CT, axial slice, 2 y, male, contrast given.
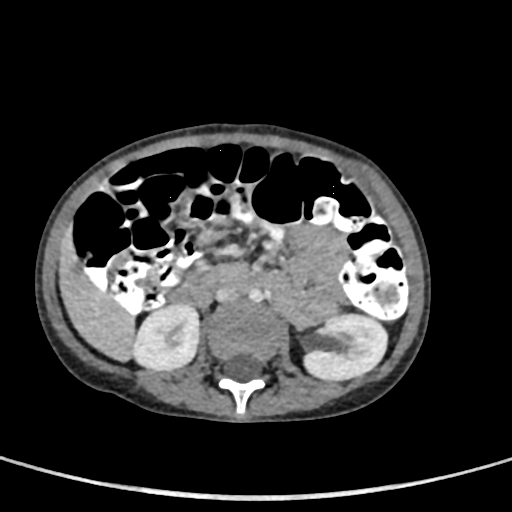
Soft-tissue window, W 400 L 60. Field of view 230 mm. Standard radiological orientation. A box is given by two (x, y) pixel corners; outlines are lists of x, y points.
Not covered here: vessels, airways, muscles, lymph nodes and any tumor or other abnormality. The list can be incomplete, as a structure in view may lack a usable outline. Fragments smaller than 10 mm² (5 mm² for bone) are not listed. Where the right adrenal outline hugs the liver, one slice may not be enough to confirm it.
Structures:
| Label | Position |
|---|---|
| Liver | outline (68, 230) (77, 265) (84, 277) (133, 319) (134, 337) (131, 356) (127, 361) (116, 359) (89, 343) (70, 318) (60, 281) (60, 251); 9.0 cm² |
| Large intestine | outline (134, 161) (141, 165) (138, 184) (115, 192) (130, 229) (131, 245) (139, 252) (171, 264) (181, 278) (169, 290) (165, 303) (137, 316) (85, 276) (76, 257) (71, 232) (72, 215) (83, 197) (111, 172); outline (277, 149) (294, 155) (327, 158) (367, 193) (388, 224) (403, 255) (408, 286) (407, 307) (399, 318) (393, 321) (377, 319) (359, 310) (349, 300) (340, 285) (338, 273) (350, 249) (344, 233) (330, 222) (280, 226) (267, 223) (255, 214) (250, 204) (250, 190) (270, 169) (272, 154); 42.5 cm² |
| Small intestine | outline (236, 141) (276, 146) (270, 155) (267, 171) (250, 186) (247, 194) (249, 207) (261, 222) (280, 228) (304, 223) (330, 225) (343, 235) (348, 253) (337, 268) (336, 278) (349, 307) (314, 325) (300, 327) (277, 313) (268, 296) (257, 288) (240, 293) (230, 285) (222, 285) (211, 303) (204, 307) (172, 301) (170, 292) (182, 281) (177, 267) (133, 245) (126, 209) (116, 194) (119, 190) (133, 190) (140, 185) (143, 166) (138, 158) (181, 145) (208, 146); 50.5 cm² |
| Right kidney | outline (176, 303) (193, 307) (198, 315) (199, 337) (194, 357) (187, 364) (173, 370) (153, 369) (140, 365) (134, 359) (132, 351) (142, 323) (151, 313); 7.3 cm² |
| Spinal canal | (222, 353)-(263, 382) |
| Left kidney | outline (345, 313) (361, 314) (378, 322) (388, 335) (385, 353) (374, 367) (357, 377) (341, 381) (315, 377) (304, 365) (305, 354) (313, 350) (343, 352) (349, 350) (355, 343) (350, 335) (331, 331) (325, 326) (327, 320); 7.2 cm² |
| Bones | outline (224, 379) (229, 379) (241, 384) (253, 380) (260, 380) (263, 384) (261, 387) (255, 389) (247, 397) (243, 411) (239, 412) (237, 409) (236, 399) (232, 392) (227, 388) (221, 386) (220, 384) (221, 381) |
| Skin surface | outline (207, 124) (275, 125) (347, 146) (374, 162) (411, 209) (421, 231) (429, 263) (427, 326) (419, 350) (404, 375) (371, 403) (348, 413) (299, 421) (244, 423) (163, 415) (87, 385) (67, 369) (52, 348) (38, 314) (35, 266) (43, 230) (58, 201) (84, 172) (106, 156) (146, 138) |